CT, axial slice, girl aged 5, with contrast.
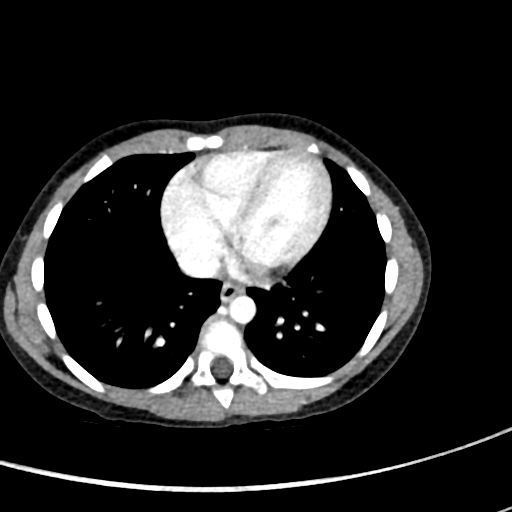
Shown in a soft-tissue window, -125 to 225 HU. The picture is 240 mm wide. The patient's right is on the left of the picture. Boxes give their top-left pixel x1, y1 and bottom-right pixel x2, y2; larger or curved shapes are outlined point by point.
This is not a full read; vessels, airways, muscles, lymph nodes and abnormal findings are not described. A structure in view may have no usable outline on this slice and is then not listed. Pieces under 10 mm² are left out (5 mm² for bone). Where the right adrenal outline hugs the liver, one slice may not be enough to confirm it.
Structures:
[{"structure": "spinal canal", "location": ["x1=212 y1=358 x2=232 y2=378"]},
{"structure": "right lung", "location": ["outline [154, 154, 191, 155, 163, 186, 157, 208, 159, 227, 179, 273, 190, 280, 218, 282, 219, 303, 200, 324, 193, 348, 169, 376, 149, 385, 131, 387, 99, 379, 68, 350, 48, 306, 44, 261, 50, 237, 62, 212, 84, 185, 120, 160] with a hole [171, 319, 178, 324, 174, 329, 178, 337, 172, 356, 169, 355, 171, 331, 167, 327] with a hole [127, 321, 128, 333, 118, 359, 114, 354, 106, 358, 105, 354, 113, 349, 115, 336, 104, 343, 102, 340, 116, 326] with a hole [150, 322, 154, 324, 155, 331, 162, 332, 168, 341, 154, 352, 147, 344, 144, 359, 139, 342]"]},
{"structure": "left lung", "location": ["outline [329, 161, 349, 177, 365, 198, 375, 219, 385, 255, 383, 295, 369, 330, 345, 362, 322, 375, 290, 375, 263, 363, 246, 340, 246, 328, 258, 315, 258, 304, 249, 289, 271, 292, 282, 288, 293, 290, 296, 295, 300, 293, 300, 289, 292, 284, 291, 274, 322, 239, 334, 208, 334, 184, 327, 165] with a hole [317, 287, 325, 289, 327, 292, 323, 297, 336, 305, 327, 307, 321, 304, 313, 292] with a hole [302, 307, 310, 312, 312, 317, 309, 320, 300, 315] with a hole [273, 309, 286, 318, 284, 338, 280, 342, 274, 338, 275, 330, 270, 325, 275, 320] with a hole [293, 317, 302, 324, 299, 333, 291, 327] with a hole [316, 319, 337, 334, 316, 332, 313, 329] with a hole [305, 331, 323, 344, 320, 346, 310, 341]"]},
{"structure": "heart", "location": ["outline [285, 149, 317, 158, 329, 175, 330, 210, 310, 248, 269, 289, 230, 278, 198, 278, 186, 274, 170, 249, 161, 220, 162, 200, 172, 178, 206, 154]"]},
{"structure": "esophagus", "location": ["x1=221 y1=282 x2=240 y2=303"]},
{"structure": "skeleton", "location": ["x1=31 y1=258 x2=43 y2=290", "x1=37 y1=304 x2=54 y2=337", "x1=43 y1=203 x2=61 y2=237", "outline [64, 356, 68, 356, 71, 358, 91, 375, 100, 384, 103, 390, 95, 390, 84, 383, 66, 365, 63, 359]", "x1=84 y1=155 x2=111 y2=180", "outline [188, 358, 192, 360, 193, 367, 183, 377, 176, 387, 169, 391, 160, 393, 154, 393, 151, 391, 153, 388, 173, 376, 182, 367]", "x1=187 y1=136 x2=222 y2=149", "outline [221, 321, 231, 325, 238, 333, 240, 337, 240, 347, 245, 355, 245, 364, 265, 385, 265, 391, 263, 393, 260, 393, 257, 388, 244, 383, 231, 383, 230, 378, 234, 372, 234, 363, 224, 353, 215, 353, 209, 362, 209, 370, 214, 379, 212, 384, 198, 385, 193, 381, 192, 378, 198, 371, 200, 354, 208, 349, 203, 342, 205, 336, 214, 323]", "x1=214 y1=389 x2=232 y2=407", "outline [253, 357, 266, 368, 285, 376, 298, 378, 331, 379, 327, 383, 312, 388, 300, 389, 274, 387, 258, 370, 252, 366, 251, 359]", "x1=348 y1=167 x2=369 y2=194", "x1=360 y1=312 x2=386 y2=355", "x1=377 y1=214 x2=391 y2=241", "x1=385 y1=259 x2=398 y2=292"]},
{"structure": "outer skin contour", "location": ["outline [265, 112, 307, 118, 340, 135, 393, 182, 419, 220, 430, 251, 429, 290, 419, 323, 395, 363, 364, 393, 331, 411, 300, 419, 252, 423, 217, 431, 176, 431, 105, 419, 59, 399, 40, 386, 1, 344, 0, 260, 1, 252, 51, 176, 86, 143, 124, 124, 150, 119, 209, 120]"]}]